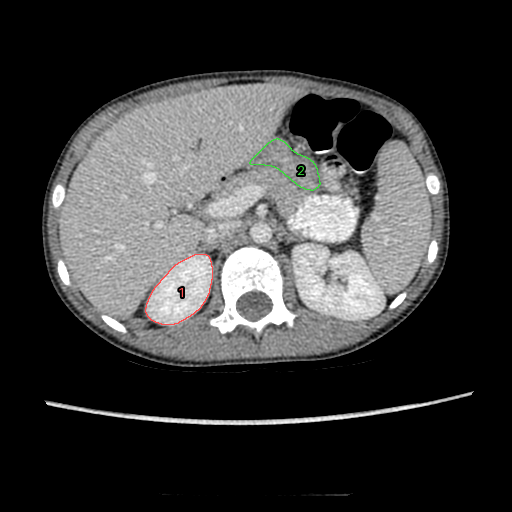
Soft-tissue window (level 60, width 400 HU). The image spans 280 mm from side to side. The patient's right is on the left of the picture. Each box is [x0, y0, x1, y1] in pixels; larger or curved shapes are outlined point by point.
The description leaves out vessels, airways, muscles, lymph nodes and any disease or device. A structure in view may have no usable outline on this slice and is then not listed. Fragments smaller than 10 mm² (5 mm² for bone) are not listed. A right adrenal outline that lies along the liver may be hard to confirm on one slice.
Axial CT, 8 y, boy, IV and oral contrast given.
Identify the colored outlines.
1: right kidney
2: stomach
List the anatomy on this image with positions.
The liver is at outline 247,84 287,86 304,90 307,94 284,111 271,137 247,160 176,213 197,224 200,244 168,266 151,283 131,316 119,317 102,309 84,294 76,282 61,240 66,191 85,153 107,128 142,106 197,91; 87.0 cm². The right kidney is at outline 194,254 206,254 211,261 212,279 205,301 198,310 178,323 161,324 151,320 145,312 145,307 152,290 175,264; 9.8 cm². Pancreas: outline 255,166 273,167 303,191 303,197 288,216 283,217 278,212 271,194 258,182 249,183 226,195 219,197 214,196 214,190 219,189 241,172; 5.7 cm². Spinal canal at [235, 291, 273, 321]. Stomach: outline 276,138 284,141 298,154 313,161 319,176 320,184 318,187 313,190 305,189 297,185 273,166 249,163 268,142; 5.4 cm². Large intestine: outline 312,95 356,100 390,123 393,133 376,150 366,171 354,171 334,151 312,152 300,137 283,126 282,119 287,110 296,102; 16.1 cm². The small intestine is at outline 331,154 337,154 342,159 359,200 358,217 353,234 337,243 311,239 296,233 287,225 302,202 308,196 323,189 319,162 323,157; 11.9 cm². The left kidney is at outline 301,243 322,244 332,256 347,250 358,252 385,296 383,309 367,319 349,320 330,317 307,306 296,289 291,264 291,251; 16.3 cm². Spleen at outline 389,140 403,142 417,161 432,215 431,232 423,257 409,283 395,293 388,293 379,281 366,258 361,240 363,222 374,206 376,161 381,148; 22.6 cm². Bones: [52, 185, 64, 206]; [58, 261, 69, 284]; [102, 315, 125, 331]; outline 246,247 261,250 277,262 282,277 283,303 294,315 291,325 286,320 279,324 270,321 259,330 253,325 237,324 232,330 222,333 210,323 223,312 225,305 221,285 224,263 234,252 with a hole 254,287 264,291 271,298 273,307 266,316 252,323 237,312 235,304 241,294; [390, 293, 405, 308]; [426, 175, 439, 193]; [428, 241, 437, 261]. The skin surface is at outline 232,70 289,70 370,88 408,109 423,126 435,148 445,175 449,202 449,239 443,268 430,291 405,319 379,339 352,353 320,361 220,367 165,365 127,353 101,338 70,311 52,284 42,240 44,196 56,161 74,131 99,107 141,86 190,74.